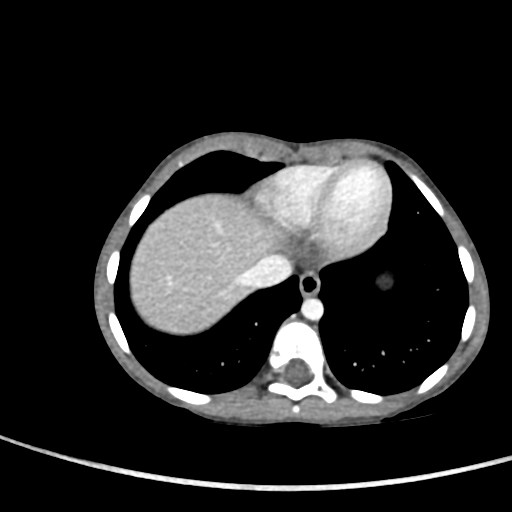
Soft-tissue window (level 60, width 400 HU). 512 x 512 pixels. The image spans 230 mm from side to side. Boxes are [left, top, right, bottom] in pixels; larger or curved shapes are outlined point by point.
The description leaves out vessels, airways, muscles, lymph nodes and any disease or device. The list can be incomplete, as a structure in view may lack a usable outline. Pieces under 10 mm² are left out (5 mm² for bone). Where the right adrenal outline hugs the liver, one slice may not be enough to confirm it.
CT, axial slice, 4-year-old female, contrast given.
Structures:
- Spinal canal: [282, 359, 310, 387]
- Right lung: outline 213,152 230,152 275,164 277,168 239,191 199,191 164,207 143,228 127,264 126,291 131,311 144,327 156,334 170,338 196,338 213,330 257,292 278,286 292,277 297,280 301,302 277,326 263,362 250,379 232,389 205,393 167,383 143,365 132,350 118,318 115,290 120,256 150,201 179,170
- Left lung: outline 388,162 412,182 443,223 457,251 467,286 467,306 459,338 438,367 407,389 375,393 349,387 332,370 320,333 320,321 326,313 320,291 324,270 342,263 361,261 388,233 394,204 394,186 386,166 with a hole 390,263 400,268 404,276 402,287 388,298 370,294 367,291 369,272 376,265
- Heart: outline 355,158 368,159 382,167 391,186 391,201 382,233 352,257 338,258 309,249 268,221 256,205 256,186 275,172 293,165 334,166
- Esophagus: [300, 273, 319, 296]
- Liver: outline 210,193 232,194 247,200 286,239 287,247 259,259 235,277 238,285 251,289 213,323 192,333 164,331 145,321 133,303 130,292 132,262 143,235 163,212 183,200
- Stomach: [375, 269, 395, 292]
- Bones: [107, 251, 118, 283]; [109, 313, 128, 352]; [129, 195, 149, 225]; [168, 388, 209, 404]; outline 292,322 303,323 315,332 323,357 322,378 324,383 335,394 333,401 327,402 321,396 315,394 309,394 295,400 284,394 270,391 269,387 273,383 282,383 298,389 309,384 315,377 309,365 300,357 292,357 277,368 270,362 279,331 282,327; [352, 390, 381, 403]; outline 412,176 415,176 421,181 435,196 443,210 442,214 440,214 430,203 418,187; [419, 365, 447, 393]; [459, 246, 474, 281]; [462, 306, 475, 340]
- Skin surface: outline 231,132 262,134 291,141 372,140 394,149 423,173 471,242 483,270 488,294 488,323 481,346 452,383 407,411 378,423 339,427 299,424 242,426 209,421 171,403 140,383 123,366 104,336 94,298 96,269 106,240 130,202 171,154 201,138